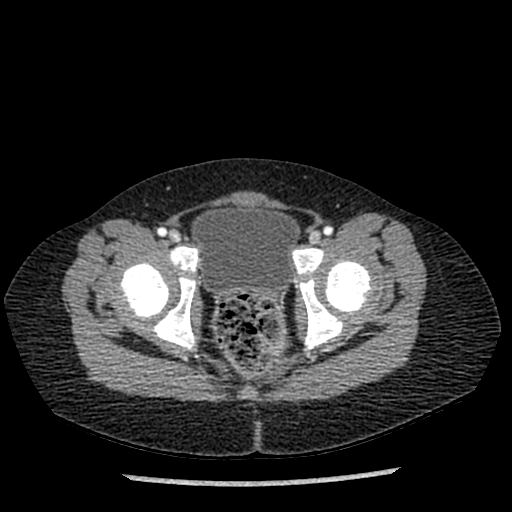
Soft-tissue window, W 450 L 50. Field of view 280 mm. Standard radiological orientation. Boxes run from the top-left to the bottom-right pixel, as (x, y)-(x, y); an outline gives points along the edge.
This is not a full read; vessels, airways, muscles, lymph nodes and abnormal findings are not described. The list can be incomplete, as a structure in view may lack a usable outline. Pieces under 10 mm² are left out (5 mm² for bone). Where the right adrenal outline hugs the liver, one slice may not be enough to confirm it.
Axial CT, 5-year-old male, IV and oral contrast given.
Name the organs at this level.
Urinary bladder, rectum, right femoral head and left femoral head.
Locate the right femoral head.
At (121, 263)-(167, 316).
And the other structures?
Urinary bladder: outline (224, 208) (273, 210) (296, 221) (299, 234) (291, 251) (291, 279) (287, 286) (278, 291) (253, 288) (213, 291) (204, 285) (201, 254) (192, 224) (200, 214)
Rectum: outline (243, 291) (259, 292) (272, 298) (279, 307) (285, 326) (285, 346) (281, 357) (273, 369) (260, 377) (247, 377) (239, 373) (226, 359) (214, 337) (213, 312) (216, 304) (224, 296)
Left femoral head: (326, 262)-(368, 311)
Other bones: outline (181, 277) (195, 281) (195, 289) (193, 291) (193, 296) (190, 303) (189, 316) (190, 327) (194, 338) (193, 345) (190, 348) (162, 339) (156, 335) (157, 333) (154, 331) (154, 326) (179, 303) (181, 297) (181, 286) (179, 279); (170, 246)-(198, 271); (293, 248)-(323, 274); outline (311, 279) (314, 282) (313, 289) (316, 299) (330, 314) (342, 323) (342, 326) (341, 331) (337, 335) (308, 349) (305, 343) (305, 338) (308, 331) (308, 316) (299, 285) (300, 283) (306, 283)
Outer skin contour: outline (224, 158) (275, 159) (325, 170) (432, 222) (456, 240) (485, 280) (499, 317) (495, 344) (473, 388) (459, 399) (388, 433) (349, 447) (296, 457) (248, 455) (207, 459) (161, 453) (97, 435) (59, 416) (34, 383) (12, 332) (5, 295) (17, 270) (50, 235) (86, 217) (130, 186) (167, 170)